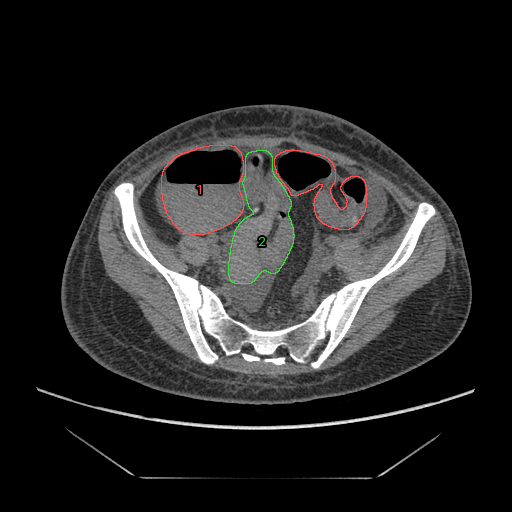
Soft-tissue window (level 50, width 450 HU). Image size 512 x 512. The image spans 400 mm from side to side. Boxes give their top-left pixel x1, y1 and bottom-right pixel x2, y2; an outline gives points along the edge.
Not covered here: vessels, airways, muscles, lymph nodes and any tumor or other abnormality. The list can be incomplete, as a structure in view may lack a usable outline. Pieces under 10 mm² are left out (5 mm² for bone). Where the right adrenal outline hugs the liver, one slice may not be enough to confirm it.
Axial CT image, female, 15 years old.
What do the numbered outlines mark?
1: large intestine
2: small intestine
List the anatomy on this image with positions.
Large intestine at outline [209, 145, 231, 145, 241, 152, 243, 173, 239, 190, 244, 205, 240, 215, 231, 223, 208, 233, 189, 234, 178, 229, 166, 213, 161, 194, 161, 175, 167, 163, 176, 156]; outline [292, 149, 320, 154, 332, 162, 335, 181, 330, 192, 341, 209, 347, 201, 340, 189, 342, 182, 350, 176, 359, 176, 364, 180, 366, 207, 353, 227, 334, 228, 322, 223, 316, 217, 313, 203, 321, 184, 298, 195, 290, 194, 276, 173, 274, 158, 280, 152]. The small intestine is at outline [256, 150, 266, 150, 272, 156, 273, 173, 291, 201, 288, 215, 294, 237, 289, 253, 277, 272, 264, 270, 251, 283, 234, 283, 228, 275, 232, 238, 238, 224, 253, 213, 242, 184, 245, 156]. Skeleton: outline [121, 184, 133, 187, 137, 224, 147, 248, 157, 261, 206, 287, 219, 299, 232, 321, 261, 332, 302, 324, 330, 295, 348, 284, 373, 277, 397, 251, 419, 206, 426, 203, 434, 213, 423, 225, 409, 257, 367, 291, 347, 331, 317, 367, 312, 364, 330, 340, 327, 330, 304, 362, 296, 360, 280, 344, 271, 353, 259, 353, 250, 342, 241, 344, 235, 353, 227, 353, 201, 320, 201, 333, 216, 355, 211, 363, 207, 363, 198, 355, 188, 334, 171, 286, 133, 247, 125, 233, 122, 209, 115, 193]; x1=244 y1=354 x2=257 y2=361; x1=267 y1=358 x2=283 y2=364. The outer skin contour is at outline [260, 104, 318, 110, 358, 126, 397, 153, 445, 202, 461, 237, 471, 284, 471, 301, 461, 331, 438, 356, 394, 379, 348, 395, 302, 403, 244, 405, 206, 401, 152, 389, 103, 367, 72, 337, 62, 310, 64, 268, 86, 211, 109, 173, 139, 146, 178, 124, 219, 110].